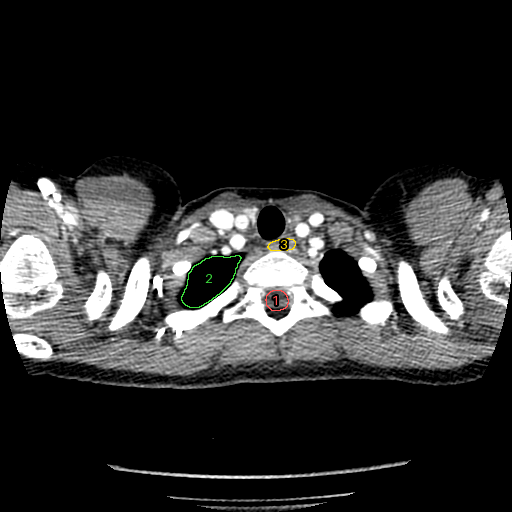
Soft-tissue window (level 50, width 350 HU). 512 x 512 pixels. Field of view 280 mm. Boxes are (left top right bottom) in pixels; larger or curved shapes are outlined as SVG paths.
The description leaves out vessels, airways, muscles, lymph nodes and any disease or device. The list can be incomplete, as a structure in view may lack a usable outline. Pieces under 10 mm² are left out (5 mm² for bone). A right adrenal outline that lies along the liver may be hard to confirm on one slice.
Pediatric CT, axial slice, male, 12 years old, with intravenous and oral contrast.
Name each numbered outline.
1: vertebral canal
2: right lung
3: esophagus
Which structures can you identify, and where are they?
- Right lung: outline M235 255H239L241 258L237 264L233 278L219 294L199 307H189L182 302L181 296L187 284L188 273L194 265L211 256L229 257Z
- Vertebral canal: outline M272 290H281L286 294L288 303L285 308L280 310H271L266 305V295Z
- Esophagus: (267 238 295 250)
- Left lung: outline M333 250L342 252L356 264L359 273L369 290V299L364 301L351 313H344L339 309L344 302V298L326 282L320 269V264L326 254Z
- Bone: outline M23 235H32L46 247L56 270L55 281L61 286L62 291L57 305L45 314L32 318L14 319L7 313L1 261L11 245Z; outline M17 334L32 335L43 340L50 347L51 353L48 357L44 358L32 357L25 354L19 350L17 341L15 339V336Z; outline M102 272L106 274L109 278L111 284V297L109 303L103 309L101 314L94 319H90L85 305L96 286L98 275Z; outline M143 258L147 260L149 265L148 287L145 300L138 312L131 320L116 329H111L109 326L122 303L121 301L123 299L131 271L135 264Z; outline M235 282L239 286L235 296L225 305L222 306L215 315L209 316L204 321L191 329L175 330L166 322V318L170 314L175 312L196 311L203 308L226 291Z; (172 261 190 275); outline M270 252H282L306 269L307 273L303 280L306 293L328 312L299 319L280 335L275 334L252 317L224 321L225 311L237 305L244 298L248 288L259 287L256 283L250 284L244 275L253 263Z with a hole M273 285H283L289 293L294 295L289 313L278 321L267 316L260 300L262 290L260 287Z; outline M315 275H317L329 288L333 290L339 296L340 299L330 301L318 295L312 287V277Z; (358 257 376 272); outline M381 301L388 302L391 305V311L383 323L382 324L381 322H379L373 324L366 321L362 317V309L372 302Z; outline M402 262L407 264L411 268L425 304L445 326L447 329L445 333L429 329L427 326L417 321L407 310L402 300L399 288L400 285L398 270Z; outline M444 278L448 281L451 289L461 302L462 312L456 318H452L450 316L442 307L438 299V286Z; outline M506 232L509 233L508 238L511 246V266L509 273V290L507 293L506 303L504 304L488 297L482 290L480 280L484 272L490 271L485 264L486 258L488 257L496 241Z
- Body surface (skin): outline M109 156H128L156 164L170 174L186 195L192 197L227 187H268L312 190L360 202L396 172L432 163L447 164L476 176L494 179L510 210L511 282L510 301L485 367L474 379L453 385L331 379L245 383L205 389L119 387L34 373L20 355L1 302V210L14 174L22 164L37 162L59 172L74 174Z